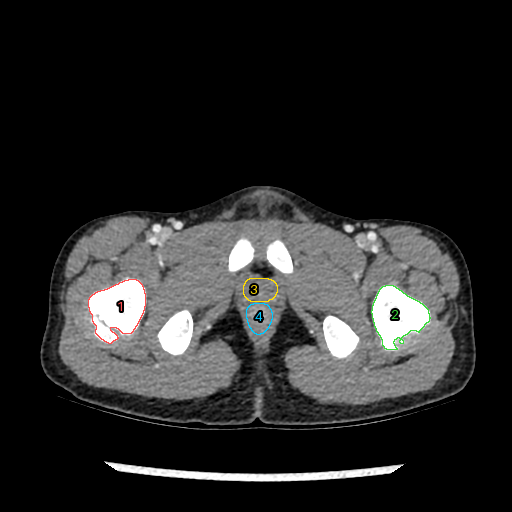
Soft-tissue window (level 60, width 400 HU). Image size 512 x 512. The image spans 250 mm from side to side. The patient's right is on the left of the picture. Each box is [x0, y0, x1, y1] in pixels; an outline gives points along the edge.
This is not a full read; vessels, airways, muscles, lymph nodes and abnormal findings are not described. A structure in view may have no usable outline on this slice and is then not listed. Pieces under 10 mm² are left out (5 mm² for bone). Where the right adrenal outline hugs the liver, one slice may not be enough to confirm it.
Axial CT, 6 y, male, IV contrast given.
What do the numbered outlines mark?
1: right proximal femur
2: left proximal femur
3: prostate
4: rectum
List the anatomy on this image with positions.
| Organ or tissue | Where |
|---|---|
| Rectum | [246, 303, 272, 334]; 1.6 cm² |
| Prostate | [243, 278, 277, 301]; 1.8 cm² |
| Right proximal femur | outline 128,279 136,279 142,284 145,293 144,310 131,333 122,333 117,328 111,327 110,329 118,338 108,343 95,333 96,326 89,311 88,299 95,292; 6.3 cm² |
| Left proximal femur | [371, 285, 430, 349]; 5.8 cm² |
| Other bones | [113, 328, 121, 335]; [158, 310, 193, 354]; [228, 240, 253, 271]; [267, 241, 292, 273]; [324, 316, 358, 357] |
| Skin surface | outline 254,186 284,189 344,216 417,222 446,235 460,251 471,284 475,359 464,386 445,399 410,411 344,425 218,426 159,423 127,417 86,403 49,378 42,365 41,347 50,282 58,254 76,230 110,214 181,211 |